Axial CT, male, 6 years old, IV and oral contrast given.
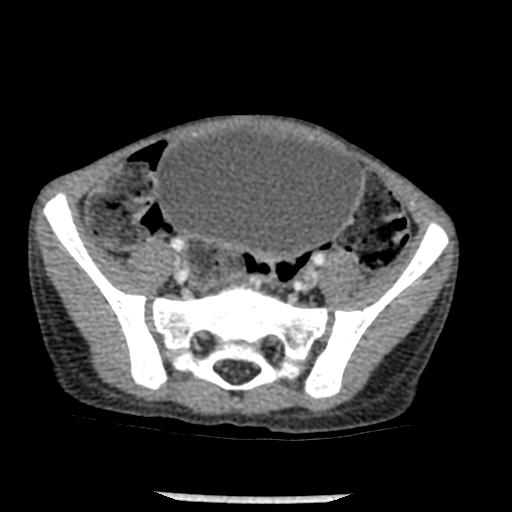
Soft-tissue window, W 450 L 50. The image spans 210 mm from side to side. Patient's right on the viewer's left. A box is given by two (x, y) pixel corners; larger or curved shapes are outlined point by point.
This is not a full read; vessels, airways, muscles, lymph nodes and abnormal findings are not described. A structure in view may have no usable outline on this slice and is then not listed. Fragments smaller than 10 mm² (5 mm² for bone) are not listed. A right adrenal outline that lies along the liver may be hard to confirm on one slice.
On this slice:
[{"structure": "large intestine", "location": ["outline (162, 138) (169, 138) (169, 141) (153, 175) (153, 196) (159, 211) (176, 235) (154, 239) (125, 252) (102, 247) (89, 234) (84, 222) (86, 196) (120, 160) (141, 146)", "outline (188, 241) (272, 257) (298, 256) (308, 251) (315, 253) (309, 263) (285, 285) (279, 286) (255, 276) (246, 276) (212, 290) (198, 292) (189, 286) (185, 275) (184, 246)", "outline (365, 168) (375, 172) (395, 192) (405, 208) (411, 226) (409, 243) (402, 256) (386, 270) (374, 274) (364, 271) (352, 257) (340, 249) (320, 249) (344, 230) (355, 213) (363, 194)"]},
{"structure": "urinary bladder", "location": ["outline (228, 128) (289, 134) (331, 146) (352, 157) (361, 169) (362, 187) (343, 228) (316, 247) (287, 255) (221, 245) (177, 229) (166, 217) (155, 187) (158, 167) (166, 150) (184, 138)"]},
{"structure": "skeleton", "location": ["outline (59, 193) (65, 196) (78, 236) (102, 275) (127, 296) (143, 298) (144, 321) (155, 342) (166, 376) (155, 389) (137, 383) (132, 376) (129, 349) (118, 317) (87, 272) (58, 239) (43, 211) (46, 204)", "outline (241, 287) (294, 307) (327, 311) (323, 333) (312, 341) (303, 359) (290, 359) (284, 342) (272, 333) (252, 342) (245, 339) (224, 341) (217, 334) (200, 329) (190, 336) (186, 348) (174, 350) (166, 346) (165, 336) (157, 330) (153, 318) (157, 299) (185, 303)", "outline (225, 344) (251, 348) (276, 371) (281, 370) (285, 362) (297, 367) (298, 371) (292, 377) (282, 375) (270, 382) (249, 389) (226, 389) (211, 381) (198, 377) (189, 369) (178, 369) (174, 364) (178, 356) (187, 352) (191, 355) (194, 362) (204, 360) (216, 351) (221, 350) with a hole (223, 358) (253, 361) (261, 368) (261, 371) (246, 384) (229, 384) (220, 378) (212, 369) (214, 363)", "outline (431, 223) (439, 226) (447, 236) (444, 248) (425, 271) (387, 303) (365, 329) (345, 365) (339, 390) (325, 397) (310, 395) (305, 388) (306, 381) (316, 360) (328, 344) (335, 312) (362, 311) (378, 301) (404, 272)"]},
{"structure": "outer skin contour", "location": ["outline (227, 114) (281, 115) (326, 128) (400, 173) (436, 201) (451, 219) (459, 248) (453, 301) (419, 385) (408, 406) (395, 418) (376, 425) (316, 434) (203, 427) (89, 407) (71, 396) (56, 377) (38, 329) (27, 272) (27, 229) (38, 195) (56, 178) (107, 154) (147, 142) (184, 122)"]}]